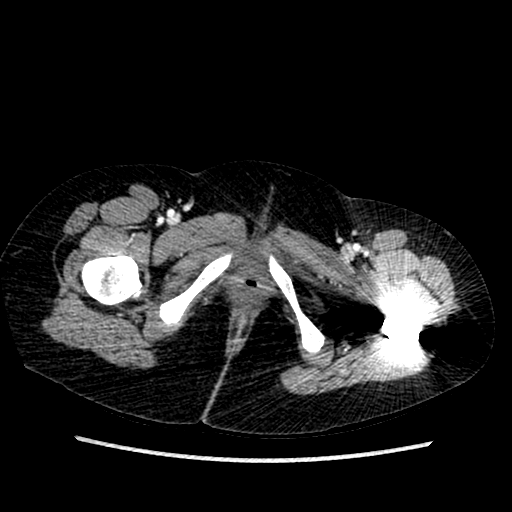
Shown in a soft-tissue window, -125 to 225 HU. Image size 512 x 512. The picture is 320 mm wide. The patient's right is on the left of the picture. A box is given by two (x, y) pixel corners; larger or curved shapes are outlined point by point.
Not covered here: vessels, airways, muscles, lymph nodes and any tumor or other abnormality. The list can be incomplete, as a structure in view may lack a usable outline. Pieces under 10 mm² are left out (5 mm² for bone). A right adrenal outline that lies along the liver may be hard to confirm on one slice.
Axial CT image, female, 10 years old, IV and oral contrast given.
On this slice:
- Right proximal femur: (82, 256)-(140, 304)
- Other bones: outline (228, 254) (230, 255) (230, 258) (227, 267) (192, 298) (176, 323) (167, 324) (160, 317) (160, 306) (188, 289) (210, 263); outline (270, 257) (275, 260) (289, 277) (300, 311) (323, 336) (323, 343) (320, 348) (315, 352) (307, 350) (302, 345) (302, 334) (296, 313) (270, 271); (382, 307)-(420, 352)
- Outer skin contour: outline (238, 160) (274, 162) (309, 172) (346, 194) (405, 208) (447, 230) (475, 262) (491, 299) (495, 332) (491, 351) (482, 367) (463, 384) (409, 409) (346, 427) (294, 436) (248, 435) (202, 425) (146, 421) (98, 405) (32, 371) (20, 354) (10, 326) (1, 297) (0, 271) (1, 249) (28, 213) (57, 186) (95, 168) (119, 164) (162, 164) (201, 170)